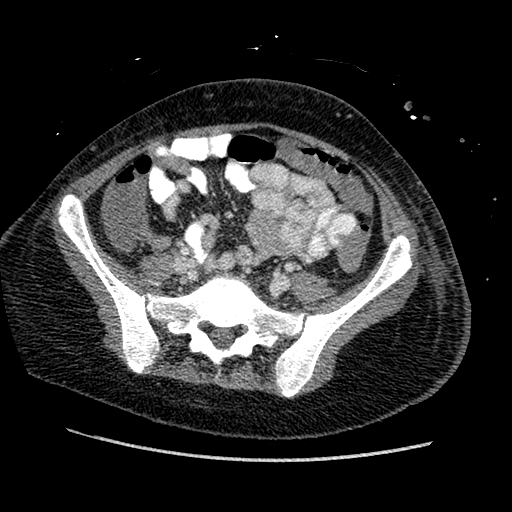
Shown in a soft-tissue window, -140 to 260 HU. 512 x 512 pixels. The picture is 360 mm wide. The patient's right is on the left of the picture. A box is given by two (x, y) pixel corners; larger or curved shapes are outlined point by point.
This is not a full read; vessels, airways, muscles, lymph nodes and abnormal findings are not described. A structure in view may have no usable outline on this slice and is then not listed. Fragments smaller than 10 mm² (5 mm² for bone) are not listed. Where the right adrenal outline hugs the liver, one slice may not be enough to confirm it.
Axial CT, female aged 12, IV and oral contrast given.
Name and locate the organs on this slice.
Large intestine: outline (144, 151) (149, 151) (153, 155) (153, 163) (146, 179) (147, 216) (152, 228) (167, 236) (170, 242) (162, 249) (136, 245) (129, 250) (123, 250) (112, 245) (102, 229) (102, 196) (111, 178); outline (283, 137) (300, 140) (338, 156) (354, 168) (370, 187) (373, 196) (373, 220) (361, 266) (355, 273) (347, 273) (341, 269) (337, 254) (340, 244) (359, 226) (357, 213) (339, 198) (326, 181) (304, 174) (280, 159) (279, 142); 42.2 cm²
Small intestine: outline (235, 132) (257, 134) (272, 140) (277, 145) (275, 161) (292, 172) (326, 184) (335, 199) (353, 211) (356, 227) (330, 252) (308, 265) (293, 257) (275, 255) (256, 266) (238, 265) (219, 272) (203, 269) (193, 259) (192, 249) (184, 241) (183, 233) (187, 226) (203, 214) (212, 214) (218, 222) (216, 248) (230, 251) (244, 241) (244, 227) (251, 206) (225, 179) (224, 170) (229, 160) (226, 156) (195, 160) (193, 162) (206, 173) (209, 195) (202, 195) (193, 185) (189, 193) (179, 198) (176, 220) (171, 221) (148, 188) (150, 171) (155, 163) (154, 152) (162, 143) (176, 138) (203, 138); 81.7 cm²
Bones: outline (67, 195) (79, 201) (87, 232) (98, 256) (125, 286) (144, 297) (145, 307) (150, 301) (148, 294) (169, 298) (186, 296) (210, 280) (222, 277) (242, 282) (276, 311) (294, 316) (303, 314) (301, 329) (293, 334) (286, 333) (270, 346) (256, 343) (249, 354) (234, 353) (216, 363) (207, 354) (192, 351) (188, 332) (174, 333) (168, 328) (173, 319) (154, 317) (146, 308) (146, 317) (154, 334) (157, 336) (161, 332) (159, 341) (162, 345) (140, 372) (133, 370) (124, 352) (121, 322) (114, 299) (59, 221) (59, 209) with a hole (203, 319) (217, 320) (226, 325) (240, 322) (245, 330) (232, 347) (220, 348) (208, 333) (199, 330) (198, 323); outline (400, 235) (409, 242) (411, 265) (403, 275) (367, 301) (331, 334) (318, 354) (310, 377) (293, 395) (284, 395) (277, 381) (278, 374) (283, 369) (277, 369) (276, 365) (282, 354) (301, 336) (308, 316) (332, 312) (352, 300) (371, 281) (390, 244)
Skin surface: outline (242, 78) (303, 84) (334, 95) (354, 107) (414, 171) (443, 220) (469, 298) (469, 340) (459, 365) (437, 391) (388, 419) (337, 435) (289, 441) (231, 439) (183, 431) (152, 423) (44, 383) (30, 373) (20, 354) (1, 294) (1, 233) (82, 149) (119, 122) (191, 86)